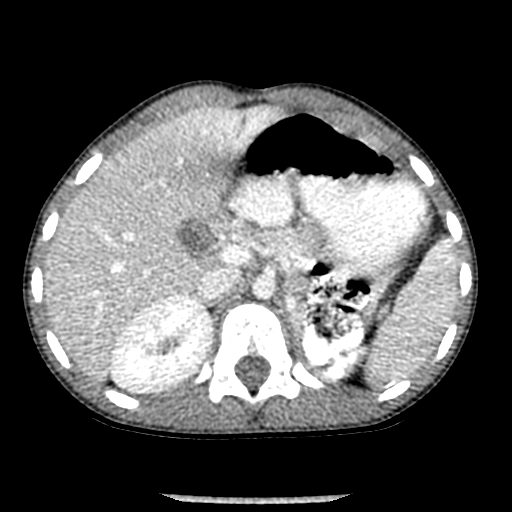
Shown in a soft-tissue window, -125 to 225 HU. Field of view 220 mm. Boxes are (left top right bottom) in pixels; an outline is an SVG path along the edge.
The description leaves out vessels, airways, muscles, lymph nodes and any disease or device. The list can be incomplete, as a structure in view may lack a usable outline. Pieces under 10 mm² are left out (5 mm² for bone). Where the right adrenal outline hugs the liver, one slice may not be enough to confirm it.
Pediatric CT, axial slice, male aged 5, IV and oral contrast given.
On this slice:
| Structure | Location |
|---|---|
| Liver | outline M256 104L274 105L284 111L262 124L237 151L215 200L246 230L227 240L204 218L198 215L184 218L176 232L177 242L208 268L190 292L169 293L136 310L124 322L111 346L106 378L98 382L91 380L76 366L62 345L44 294L46 255L64 213L113 153L164 119L188 108L243 109Z |
| Right kidney | outline M173 295L195 298L208 310L213 327L209 350L197 371L175 389L143 394L126 391L112 380V350L125 326L138 312Z |
| Gallbladder | (178 218 219 262) |
| Stomach | outline M297 110L311 112L389 154L407 169L425 194L431 207L427 227L411 255L394 273H360L340 262L297 200L291 220L276 228L250 225L230 213L221 203L240 152L268 123Z |
| Vertebral canal | (234 353 270 387) |
| Pancreas | outline M283 228H291L296 232L305 244L309 255L303 281L299 318L294 326L286 308L282 260L269 251L257 246L250 238V235L253 233Z |
| Small bowel | outline M296 212H298L304 217L323 242L328 251L326 256L316 255L313 258L310 257V250L308 244L292 224Z; outline M379 278H389L391 280L377 302L378 308L387 304L388 309L380 325L371 331H368L365 320V312L374 292L375 281Z |
| Large bowel | outline M317 258L328 261L346 274L372 282L369 300L361 312L367 351L348 374L333 384L324 380L321 369L306 357L302 349L305 281L310 264Z |
| Spleen | outline M444 237L452 241L457 265V289L449 321L435 349L420 366L396 383L375 389L365 379L374 337L428 252Z |
| Bone | (31 268 42 301); (43 212 58 239); (47 332 70 367); (74 153 101 184); (106 390 137 408); outline M243 304L262 305L277 318L292 363L289 375L299 385L295 397L275 394L257 398L259 389L271 370L270 363L262 355L245 354L233 367L250 400L225 394L214 402L209 397L214 372L202 381L197 380L206 362L213 370L214 359L222 341L225 318L230 310Z; (292 362 321 388); (379 380 409 400); (410 156 434 185); (436 324 456 359); (446 212 461 241); (459 263 471 295) |
| Body surface (skin) | outline M193 80H220L249 86L305 82L343 91L372 106L399 126L423 149L444 177L463 211L473 240L477 261L475 310L466 338L449 369L428 393L402 413L374 425L333 431L241 435L166 433L123 425L98 415L73 397L46 366L28 326L22 289L30 237L46 198L77 156L111 123L157 92Z |